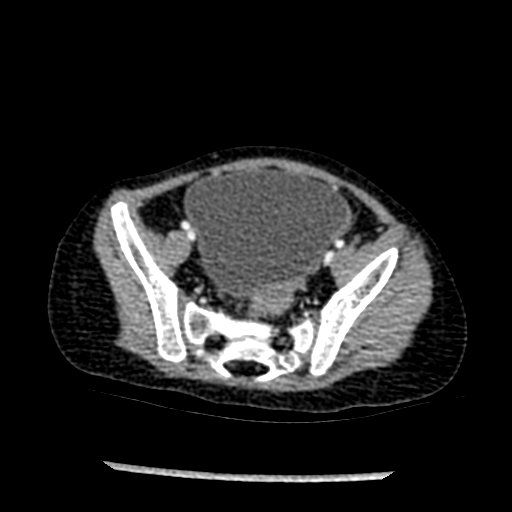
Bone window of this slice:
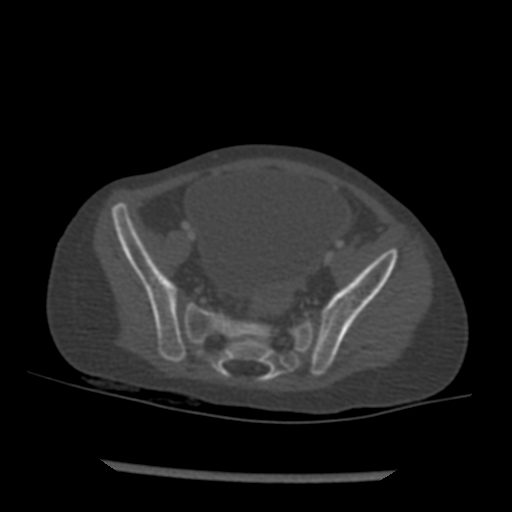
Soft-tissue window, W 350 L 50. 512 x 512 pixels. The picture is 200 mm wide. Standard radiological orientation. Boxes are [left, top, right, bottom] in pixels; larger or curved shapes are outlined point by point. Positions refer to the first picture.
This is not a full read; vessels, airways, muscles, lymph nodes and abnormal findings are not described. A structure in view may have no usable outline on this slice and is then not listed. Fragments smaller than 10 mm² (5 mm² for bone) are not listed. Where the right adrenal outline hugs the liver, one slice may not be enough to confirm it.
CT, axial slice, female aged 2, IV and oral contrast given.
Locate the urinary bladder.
Outline 248,169 277,169 284,174 322,182 345,201 349,221 309,270 259,283 245,296 238,296 220,288 206,273 198,234 186,216 184,198 190,185 200,178.
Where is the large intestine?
Outline 300,276 305,277 303,287 285,312 272,317 259,316 253,318 249,316 249,299 250,295 255,289 264,284 291,280.
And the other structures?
Bones: outline 118,202 126,205 133,226 152,261 177,289 176,314 185,352 184,357 179,361 164,358 158,350 158,337 151,304 141,280 121,248 114,227 111,208; outline 190,302 204,310 222,314 232,321 268,326 270,335 266,338 266,345 275,352 295,351 296,339 292,331 306,321 312,328 311,343 304,352 298,352 300,361 293,370 274,378 257,379 266,374 270,367 254,359 238,358 228,359 221,364 229,374 222,375 208,361 197,359 193,353 198,345 187,336 182,319 182,314 with a hole 216,331 228,336 231,343 222,352 212,354 202,343; outline 391,248 396,249 397,257 387,281 353,321 329,366 323,373 313,374 311,372 312,352 322,323 322,310 335,293 378,256
Skin surface: outline 252,144 303,148 334,158 366,176 421,223 455,281 467,324 463,357 455,374 442,389 418,401 389,407 337,413 266,411 218,405 123,383 107,383 87,375 62,354 48,321 48,284 60,240 84,204 102,188 124,178 154,172 216,150